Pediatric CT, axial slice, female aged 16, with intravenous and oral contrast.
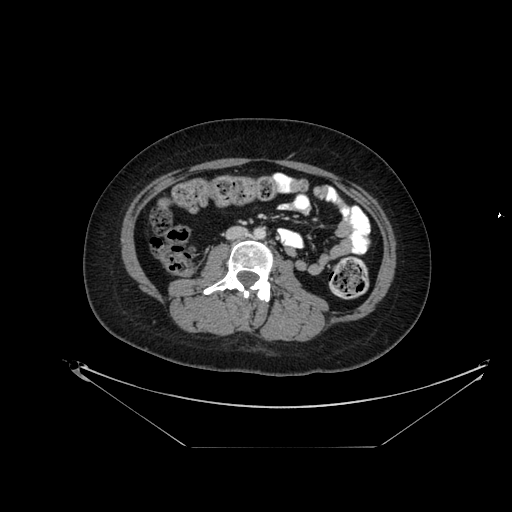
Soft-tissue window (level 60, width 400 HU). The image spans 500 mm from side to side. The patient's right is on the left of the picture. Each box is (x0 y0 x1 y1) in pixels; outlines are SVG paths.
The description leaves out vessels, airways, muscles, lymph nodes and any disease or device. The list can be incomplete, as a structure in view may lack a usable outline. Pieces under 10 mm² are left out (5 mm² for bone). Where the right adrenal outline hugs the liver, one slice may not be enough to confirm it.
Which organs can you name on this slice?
Small bowel and large bowel.
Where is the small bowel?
Outline M278 171L293 176L295 178V188L299 192L304 193L308 198L311 205V209L306 215L299 211L277 208L279 204L292 202L297 195L296 193H278L277 186L273 176L274 173Z; (277 228 303 257); outline M323 184L332 186L349 206L358 205L360 207L369 220L370 243L364 253H348L335 257L329 260L317 274L312 275L306 268L302 271L297 269L295 266L296 261L302 260L308 267L316 263L322 253L328 254L330 249L342 239L335 234V230L342 218L340 210L334 203L316 196L313 192L316 186Z.
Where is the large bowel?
Outline M222 175L253 178L270 176L275 185V195L266 201L255 198L246 204L231 203L225 207H216L209 197L207 204H198V210L194 213L171 203L167 208L172 213V223L190 228L186 249L203 254L204 257L190 276L183 277L166 270L153 257L147 241L146 222L151 208L159 198L166 197L176 184L194 178L208 181Z; (296 178 308 191); (327 256 369 299).
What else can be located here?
- Bone: outline M248 240L263 244L271 254L272 262L267 274V281L270 286L268 300L260 299L257 294L259 291L251 288L259 279V276L255 272L246 269L240 270L236 274V278L249 293L247 297L237 288L229 289L227 287L223 290H214L205 294V289L220 281L228 272V261L233 247L240 242Z
- Body surface (skin): outline M224 118H285L332 128L378 154L408 191L429 240V290L423 309L411 329L377 359L347 371L284 377L210 371L173 363L137 349L108 332L94 315L84 286L82 259L86 229L98 198L121 168L150 144L182 128Z